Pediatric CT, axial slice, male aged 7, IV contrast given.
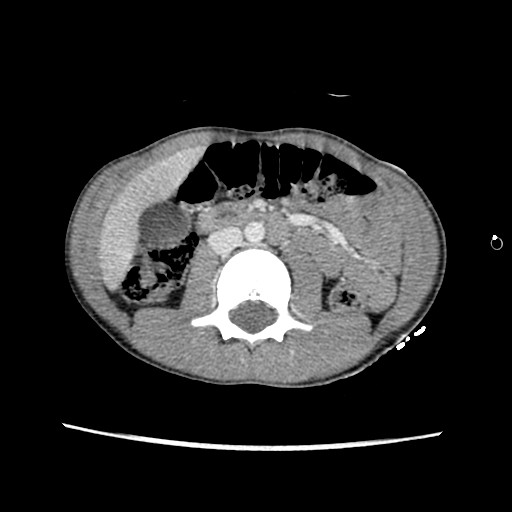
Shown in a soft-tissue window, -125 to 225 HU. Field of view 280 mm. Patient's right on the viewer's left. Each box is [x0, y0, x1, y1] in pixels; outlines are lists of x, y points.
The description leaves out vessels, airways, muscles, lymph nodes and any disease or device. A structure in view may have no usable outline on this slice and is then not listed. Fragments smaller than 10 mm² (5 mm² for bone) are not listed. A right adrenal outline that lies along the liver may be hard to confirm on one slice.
Anatomy:
Liver: outline 195,146 204,146 205,149 176,189 167,198 147,205 140,212 136,222 137,241 117,289 111,291 106,284 100,256 102,224 110,206 124,185 137,173 166,156. Gallbladder at outline 160,204 174,204 189,213 191,218 189,231 187,235 179,241 171,243 155,242 145,239 140,234 140,220 142,215 149,208. The duodenum is at outline 216,210 231,212 274,212 286,218 290,226 290,233 282,244 273,245 267,238 266,222 261,219 256,219 243,225 225,226 213,232 204,234 200,230 200,218 204,213. The small intestine is at outline 378,192 385,197 395,215 402,245 402,268 396,278 396,296 393,303 380,312 374,311 366,296 345,277 326,275 315,257 298,242 297,229 300,227 323,234 349,250 351,246 335,227 318,215 288,207 291,202 321,207 339,199 364,200. Large intestine at outline 193,231 199,235 200,241 189,263 184,285 171,300 157,304 141,304 128,301 120,294 119,288 122,280 142,242 175,245 184,241; outline 224,139 280,141 321,150 367,173 377,187 361,198 337,197 326,204 313,206 297,197 276,201 236,199 202,208 172,201 173,194 210,144; outline 338,286 343,286 353,292 368,304 371,307 371,310 364,313 354,313 331,309 328,306 328,298 331,290. The skeleton is at outline 254,248 268,251 283,264 290,286 290,297 284,313 297,322 311,326 310,329 292,327 284,332 281,341 268,337 251,342 246,338 233,336 224,339 220,329 214,324 192,324 193,320 209,315 218,308 217,282 223,267 236,254 with a hole 246,299 261,299 283,315 260,332 248,334 227,317 230,308. The outer skin contour is at outline 196,127 220,127 251,133 285,128 321,130 339,136 407,173 433,205 446,241 446,265 441,286 414,331 360,372 326,385 303,388 216,385 195,381 158,369 118,345 83,309 68,281 64,239 72,209 89,179 110,161 175,132.